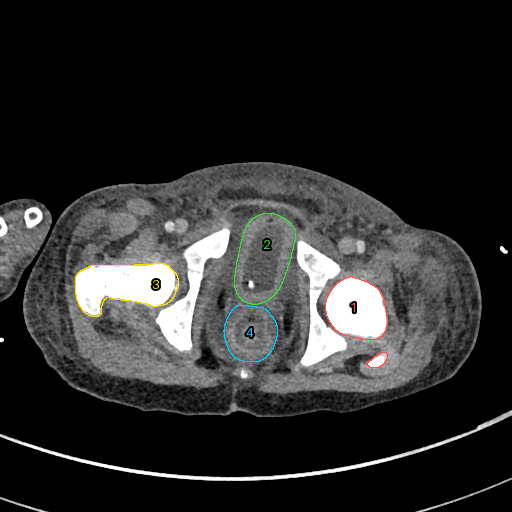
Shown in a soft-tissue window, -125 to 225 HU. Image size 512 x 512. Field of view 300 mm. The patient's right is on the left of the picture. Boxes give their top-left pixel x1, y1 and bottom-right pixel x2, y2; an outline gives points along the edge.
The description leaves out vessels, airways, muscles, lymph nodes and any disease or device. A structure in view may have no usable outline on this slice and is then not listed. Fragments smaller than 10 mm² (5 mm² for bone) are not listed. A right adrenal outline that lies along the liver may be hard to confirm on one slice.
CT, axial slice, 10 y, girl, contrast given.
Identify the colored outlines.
1: left proximal femur
2: urinary bladder
3: right proximal femur
4: rectum
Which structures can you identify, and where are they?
| Organ or tissue | Where |
|---|---|
| Urinary bladder | outline [262, 213, 274, 213, 289, 221, 295, 230, 295, 240, 285, 276, 277, 292, 262, 303, 251, 304, 243, 301, 236, 293, 234, 275, 244, 229, 252, 218] |
| Rectum | outline [237, 305, 263, 307, 276, 322, 277, 336, 273, 348, 265, 358, 259, 361, 239, 360, 230, 353, 226, 345, 223, 331, 224, 324, 231, 310] |
| Right proximal femur | outline [153, 263, 168, 265, 178, 278, 175, 294, 166, 304, 152, 306, 107, 297, 102, 303, 101, 313, 98, 316, 88, 315, 79, 306, 75, 294, 75, 276, 80, 270, 90, 265] |
| Left proximal femur | outline [349, 276, 369, 282, 377, 287, 383, 296, 387, 325, 382, 336, 377, 339, 361, 339, 339, 333, 326, 316, 325, 301, 329, 291, 337, 282]; x1=366 y1=352 x2=387 y2=367 |
| Other bones | x1=1 y1=218 x2=7 y2=236; x1=24 y1=207 x2=42 y2=227; outline [223, 229, 229, 232, 225, 251, 219, 257, 208, 257, 203, 263, 191, 319, 191, 347, 187, 350, 179, 350, 167, 340, 156, 319, 162, 310, 184, 298, 189, 291, 189, 268, 185, 257, 186, 250, 201, 239]; x1=240 y1=370 x2=248 y2=377; outline [300, 241, 305, 242, 329, 258, 339, 268, 339, 271, 333, 277, 328, 278, 324, 285, 320, 287, 321, 290, 316, 300, 316, 311, 325, 326, 341, 336, 346, 343, 344, 349, 336, 351, 310, 365, 304, 365, 301, 362, 308, 346, 311, 288, 310, 277, 301, 268, 297, 260, 297, 246] |
| Outer skin contour | outline [237, 162, 275, 162, 321, 172, 367, 193, 411, 224, 444, 234, 456, 242, 474, 267, 481, 294, 477, 337, 459, 369, 444, 382, 408, 397, 349, 413, 319, 411, 291, 417, 147, 411, 97, 399, 74, 389, 56, 375, 28, 331, 20, 300, 16, 296, 0, 297, 1, 203, 30, 199, 57, 212, 81, 196, 105, 186, 165, 182, 201, 168] |